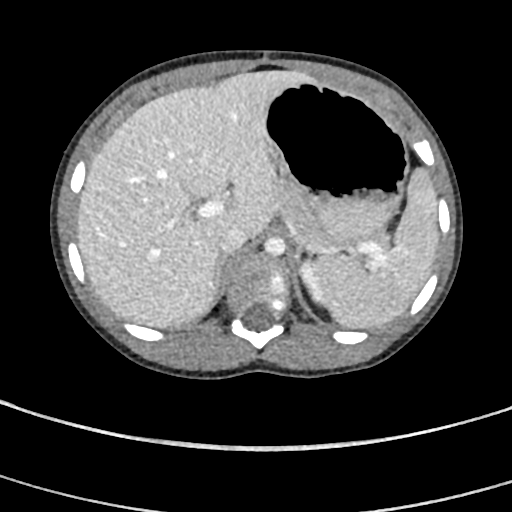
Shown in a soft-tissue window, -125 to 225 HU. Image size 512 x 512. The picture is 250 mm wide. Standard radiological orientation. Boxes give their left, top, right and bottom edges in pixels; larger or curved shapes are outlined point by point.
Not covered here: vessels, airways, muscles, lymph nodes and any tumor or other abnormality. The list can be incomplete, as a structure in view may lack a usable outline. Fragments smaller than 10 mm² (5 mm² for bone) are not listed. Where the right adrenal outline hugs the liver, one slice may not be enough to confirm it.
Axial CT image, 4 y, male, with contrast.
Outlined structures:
- Liver: outline (274, 70) (302, 72) (315, 80) (297, 79) (276, 88) (259, 111) (259, 132) (273, 157) (279, 184) (273, 217) (255, 235) (241, 227) (231, 227) (222, 234) (218, 241) (211, 295) (205, 310) (195, 320) (164, 329) (118, 317) (94, 287) (78, 240) (82, 191) (96, 155) (134, 111) (153, 100) (180, 90) (218, 84) (238, 74)
- Spinal canal: left=243, top=300, right=271, bottom=328
- Stomach: outline (296, 82) (334, 88) (363, 100) (405, 142) (409, 165) (399, 207) (385, 228) (371, 232) (362, 241) (341, 244) (333, 236) (322, 223) (313, 200) (292, 179) (277, 150) (262, 133) (263, 106) (276, 91)
- Pancreas: outline (295, 187) (298, 187) (312, 202) (316, 209) (320, 223) (334, 239) (337, 245) (323, 246) (306, 239) (300, 234) (284, 210) (286, 200); left=372, top=230, right=391, bottom=250
- Left adrenal gland: left=295, top=246, right=303, bottom=266
- Left kidney: outline (305, 259) (310, 259) (312, 262) (313, 271) (326, 297) (326, 307) (319, 305) (313, 300) (302, 280) (299, 268)
- Spleen: outline (417, 167) (424, 168) (429, 174) (437, 199) (437, 248) (427, 279) (410, 304) (392, 319) (370, 328) (344, 325) (332, 315) (328, 297) (315, 270) (315, 260) (320, 255) (334, 253) (362, 259) (385, 254) (393, 245) (408, 196) (409, 178)
- Skeleton: left=68, top=243, right=83, bottom=280; left=70, top=162, right=84, bottom=192; left=125, top=324, right=162, bottom=340; outline (235, 320) (238, 320) (243, 328) (248, 331) (253, 331) (256, 333) (266, 331) (277, 325) (280, 325) (283, 328) (283, 330) (281, 333) (272, 337) (261, 347) (258, 348) (249, 340) (235, 334) (232, 331) (232, 324); left=334, top=331, right=366, bottom=344; left=411, top=276, right=436, bottom=313; left=414, top=140, right=433, bottom=164; left=439, top=200, right=449, bottom=232
- Outer skin contour: outline (218, 50) (309, 52) (365, 66) (399, 86) (421, 110) (443, 144) (461, 200) (462, 242) (457, 271) (433, 317) (387, 359) (358, 371) (319, 378) (252, 373) (218, 380) (183, 379) (150, 370) (121, 354) (89, 325) (70, 299) (54, 259) (49, 220) (54, 179) (67, 145) (90, 113) (132, 76) (166, 60)